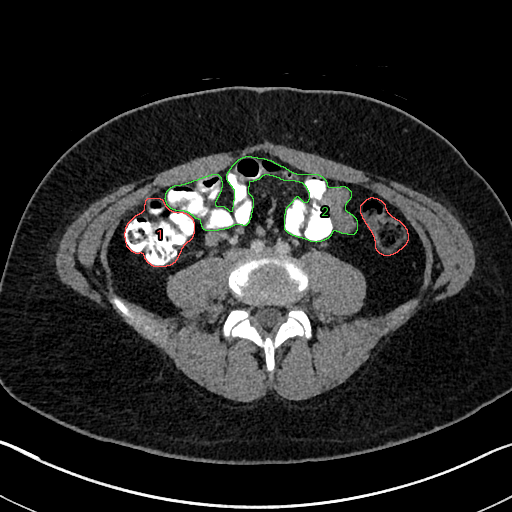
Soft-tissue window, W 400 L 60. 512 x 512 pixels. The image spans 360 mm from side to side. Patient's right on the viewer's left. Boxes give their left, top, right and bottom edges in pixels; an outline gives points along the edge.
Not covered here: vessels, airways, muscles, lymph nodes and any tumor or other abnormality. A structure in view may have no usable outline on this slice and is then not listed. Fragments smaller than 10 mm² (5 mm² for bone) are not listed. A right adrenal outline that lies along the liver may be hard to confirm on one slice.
Pediatric CT, axial slice, boy aged 13, contrast given.
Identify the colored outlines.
1: large intestine
2: small intestine
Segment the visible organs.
Small intestine at outline (245, 156) (271, 160) (297, 174) (318, 174) (329, 187) (347, 187) (351, 197) (345, 209) (357, 220) (356, 232) (347, 234) (334, 230) (328, 238) (316, 242) (288, 233) (284, 229) (286, 207) (296, 196) (306, 202) (309, 193) (301, 182) (268, 174) (249, 182) (248, 192) (253, 198) (253, 207) (246, 225) (205, 230) (199, 219) (166, 204) (165, 193) (170, 187) (218, 174) (222, 187) (215, 204) (231, 211) (234, 190) (226, 174) (238, 159). Large intestine: outline (147, 198) (160, 198) (170, 210) (186, 213) (193, 219) (193, 236) (183, 246) (175, 262) (170, 265) (153, 266) (146, 261) (142, 253) (135, 253) (126, 246) (125, 227) (135, 215) (144, 209); outline (370, 197) (381, 200) (385, 204) (387, 211) (399, 220) (407, 229) (408, 240) (406, 244) (393, 254) (383, 255) (376, 250) (374, 237) (362, 218) (360, 205). Bones at left=116, top=301, right=127, bottom=313; outline (235, 310) (241, 310) (247, 313) (247, 319) (250, 325) (255, 329) (263, 341) (266, 339) (273, 341) (276, 338) (280, 327) (287, 321) (289, 314) (293, 311) (301, 311) (305, 314) (309, 321) (310, 334) (309, 336) (294, 335) (288, 337) (276, 346) (273, 350) (273, 367) (269, 369) (266, 362) (265, 350) (261, 345) (245, 337) (230, 333) (227, 335) (224, 332) (226, 320); outline (261, 260) (266, 261) (264, 263) (261, 263) (249, 272) (246, 283) (240, 288) (241, 292) (239, 294) (236, 293) (231, 288) (228, 282) (231, 273) (248, 262); outline (286, 263) (292, 264) (298, 268) (307, 278) (307, 284) (303, 289) (299, 289) (298, 283) (290, 276) (284, 265). Skin surface at outline (220, 86) (288, 86) (361, 94) (401, 108) (453, 144) (510, 213) (510, 393) (440, 431) (372, 453) (327, 461) (218, 465) (168, 459) (91, 439) (31, 411) (1, 387) (1, 269) (24, 210) (42, 179) (75, 142) (111, 118) (147, 102).